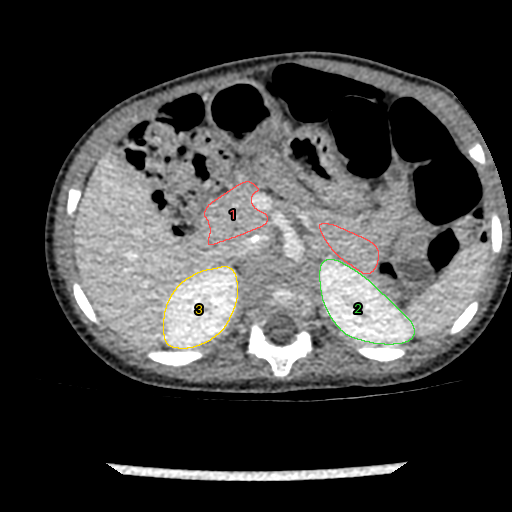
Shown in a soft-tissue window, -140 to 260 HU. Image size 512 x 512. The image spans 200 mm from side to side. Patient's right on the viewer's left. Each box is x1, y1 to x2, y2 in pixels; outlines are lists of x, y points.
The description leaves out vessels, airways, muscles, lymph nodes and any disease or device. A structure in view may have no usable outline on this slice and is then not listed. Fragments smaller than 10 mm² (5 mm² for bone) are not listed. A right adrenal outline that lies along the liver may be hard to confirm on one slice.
Axial CT image, 4 y, female, with intravenous contrast.
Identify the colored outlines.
1: pancreas
2: left kidney
3: right kidney
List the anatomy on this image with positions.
- Liver: outline [111, 148, 124, 170, 144, 191, 166, 230, 183, 246, 189, 259, 195, 259, 215, 246, 227, 247, 220, 262, 190, 273, 171, 291, 162, 310, 161, 341, 154, 346, 129, 341, 103, 320, 86, 292, 76, 262, 75, 229, 80, 207, 96, 165]; 22.0 cm²
- Large intestine: outline [189, 92, 203, 97, 207, 123, 233, 153, 234, 159, 222, 186, 206, 199, 189, 234, 179, 238, 165, 225, 146, 190, 126, 169, 115, 149, 125, 132, 148, 111, 170, 98]; outline [284, 62, 300, 62, 337, 72, 375, 84, 393, 94, 415, 96, 425, 103, 448, 126, 477, 169, 485, 197, 487, 242, 466, 247, 444, 270, 434, 270, 425, 253, 434, 229, 415, 210, 408, 168, 395, 160, 378, 179, 367, 182, 355, 177, 344, 165, 324, 125, 295, 122, 264, 87, 266, 72]; 44.5 cm²
- Right kidney: outline [221, 266, 231, 268, 237, 281, 235, 306, 224, 328, 210, 340, 193, 347, 178, 348, 168, 345, 163, 334, 163, 318, 166, 304, 173, 291, 193, 274]; 7.0 cm²
- Duodenum: x1=187 y1=219 x2=207 y2=257
- Pancreas: outline [245, 181, 253, 183, 258, 188, 252, 195, 251, 202, 255, 208, 266, 214, 266, 223, 235, 237, 214, 244, 208, 244, 210, 228, 204, 216, 206, 207, 236, 185]; outline [321, 223, 336, 225, 372, 242, 378, 250, 378, 260, 373, 271, 370, 273, 362, 273, 340, 258, 324, 239, 319, 228, 319, 224]; 6.4 cm²
- Stomach: outline [242, 79, 256, 82, 278, 106, 284, 132, 300, 127, 316, 127, 325, 131, 342, 167, 367, 189, 371, 197, 371, 207, 367, 212, 349, 215, 325, 202, 296, 174, 279, 144, 273, 143, 244, 155, 227, 142, 208, 118, 208, 103, 219, 86]; 13.0 cm²
- Small intestine: outline [264, 151, 276, 153, 318, 202, 350, 218, 360, 218, 371, 212, 375, 203, 374, 191, 392, 166, 402, 165, 407, 172, 413, 212, 421, 223, 431, 228, 423, 254, 435, 274, 432, 283, 421, 293, 406, 299, 395, 287, 378, 285, 371, 278, 379, 265, 380, 250, 369, 238, 328, 221, 314, 223, 292, 201, 249, 179, 226, 185, 228, 172, 236, 162]; 13.8 cm²
- Spinal canal: outline [275, 311, 285, 311, 292, 317, 294, 321, 294, 329, 290, 335, 283, 338, 277, 338, 270, 335, 267, 331, 265, 326, 266, 319, 271, 313]
- Left kidney: outline [326, 259, 338, 260, 368, 279, 411, 321, 414, 328, 412, 338, 402, 343, 373, 343, 351, 337, 340, 330, 330, 317, 320, 290, 319, 270]; 7.6 cm²
- Spleen: x1=382 y1=287 x2=399 y2=301; outline [476, 245, 483, 245, 487, 248, 487, 260, 472, 296, 449, 323, 437, 331, 419, 337, 407, 313, 408, 305, 425, 293, 464, 251]; 5.7 cm²
- Bones: x1=67 y1=189 x2=80 y2=213; x1=73 y1=284 x2=96 y2=321; x1=148 y1=349 x2=201 y2=366; outline [254, 325, 257, 325, 262, 331, 265, 340, 268, 343, 277, 347, 290, 345, 297, 339, 298, 334, 304, 331, 309, 335, 311, 349, 305, 356, 295, 360, 285, 375, 277, 376, 274, 374, 270, 363, 266, 359, 258, 357, 249, 352, 249, 340, 251, 330]; x1=358 y1=344 x2=404 y2=361; x1=451 y1=302 x2=477 y2=333; x1=469 y1=144 x2=484 y2=163; x1=491 y1=215 x2=502 y2=251
- Skin surface: outline [317, 54, 349, 56, 396, 68, 438, 84, 455, 98, 478, 132, 497, 181, 510, 203, 507, 208, 511, 239, 511, 272, 507, 287, 510, 292, 483, 331, 458, 357, 427, 377, 400, 385, 288, 394, 206, 393, 147, 385, 113, 369, 74, 330, 56, 299, 48, 274, 46, 215, 56, 177, 67, 155, 102, 115, 139, 92, 239, 60, 291, 59]